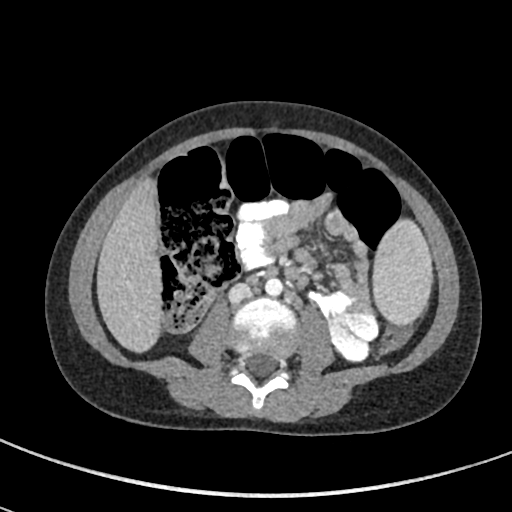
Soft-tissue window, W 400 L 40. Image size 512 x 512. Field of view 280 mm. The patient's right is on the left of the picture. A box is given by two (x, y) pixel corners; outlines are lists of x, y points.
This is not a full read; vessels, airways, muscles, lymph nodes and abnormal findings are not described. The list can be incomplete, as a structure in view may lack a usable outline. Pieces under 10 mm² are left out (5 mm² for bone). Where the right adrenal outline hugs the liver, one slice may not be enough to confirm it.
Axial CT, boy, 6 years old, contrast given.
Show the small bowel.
Outline (333, 146) (354, 154) (362, 161) (358, 175) (335, 195) (338, 212) (367, 250) (368, 288) (378, 323) (378, 336) (369, 342) (367, 358) (358, 362) (344, 359) (335, 350) (321, 308) (307, 297) (312, 290) (334, 293) (340, 284) (326, 265) (353, 260) (352, 249) (346, 239) (341, 234) (332, 235) (324, 228) (322, 221) (325, 215) (322, 214) (307, 230) (301, 229) (297, 233) (298, 245) (271, 263) (248, 271) (244, 270) (235, 238) (239, 222) (237, 212) (243, 203) (256, 204) (275, 199) (305, 202) (320, 198) (327, 185) (325, 151).
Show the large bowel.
Outline (269, 132) (299, 134) (319, 145) (324, 163) (323, 192) (315, 198) (303, 200) (286, 199) (273, 188) (269, 195) (258, 201) (244, 202) (234, 196) (229, 212) (236, 222) (233, 243) (242, 274) (217, 296) (192, 330) (170, 333) (162, 323) (157, 282) (155, 179) (158, 169) (174, 156) (203, 144) (214, 146) (223, 163) (226, 149) (233, 139) (252, 135) (261, 142); outline (366, 168) (376, 168) (386, 175) (401, 197) (400, 216) (383, 234) (373, 250) (363, 243) (356, 229) (343, 216) (337, 204) (338, 195) (353, 183); (378, 322)-(414, 355).
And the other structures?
Liver: outline (149, 178) (153, 181) (154, 192) (159, 329) (152, 346) (138, 352) (123, 346) (104, 320) (97, 294) (97, 269) (102, 246) (118, 213) (136, 187)
Spleen: outline (406, 217) (417, 225) (427, 244) (432, 263) (432, 284) (421, 315) (412, 323) (398, 325) (389, 321) (378, 309) (373, 296) (372, 278) (374, 259) (381, 240) (400, 219)
Bone: outline (238, 374) (245, 375) (257, 388) (263, 387) (274, 378) (281, 375) (285, 376) (287, 384) (285, 387) (276, 388) (268, 392) (265, 395) (262, 404) (259, 407) (256, 407) (253, 403) (252, 393) (244, 386) (235, 383) (232, 380); (236, 298)-(293, 336)
Body surface (skin): outline (244, 100) (318, 106) (373, 128) (417, 164) (458, 219) (477, 267) (481, 290) (481, 332) (475, 359) (464, 383) (454, 397) (430, 417) (397, 431) (343, 436) (239, 430) (174, 431) (137, 425) (107, 415) (83, 399) (61, 373) (46, 326) (45, 285) (56, 241) (77, 204) (117, 160) (159, 127) (200, 108)